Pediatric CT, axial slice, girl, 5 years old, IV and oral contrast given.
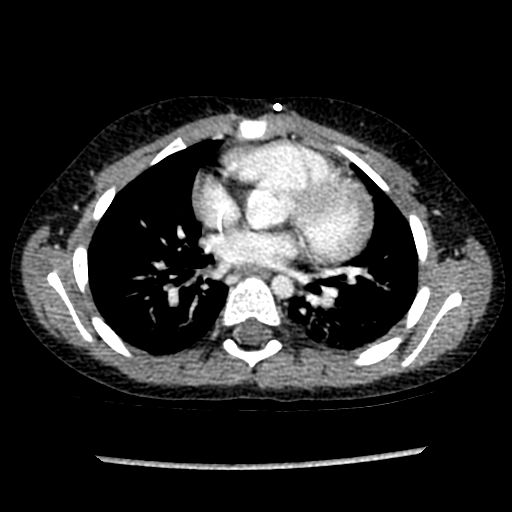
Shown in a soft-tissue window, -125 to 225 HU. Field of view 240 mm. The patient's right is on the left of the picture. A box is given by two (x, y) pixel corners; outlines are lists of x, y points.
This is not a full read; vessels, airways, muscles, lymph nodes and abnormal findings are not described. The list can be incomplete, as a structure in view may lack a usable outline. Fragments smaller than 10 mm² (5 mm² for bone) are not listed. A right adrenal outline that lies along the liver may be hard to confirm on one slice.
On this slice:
Right breast: outline (198, 96) (220, 98) (229, 106) (221, 111) (173, 125) (142, 141) (89, 176) (80, 177) (72, 169) (70, 163) (82, 150) (122, 119) (157, 104)
Right lung: outline (208, 140) (217, 141) (218, 145) (196, 169) (189, 190) (189, 205) (199, 227) (199, 234) (191, 241) (204, 264) (187, 267) (169, 265) (161, 258) (151, 259) (148, 263) (153, 270) (145, 269) (142, 273) (138, 271) (126, 277) (133, 282) (147, 281) (149, 288) (159, 288) (163, 293) (159, 305) (185, 316) (175, 326) (178, 335) (189, 326) (195, 328) (194, 313) (200, 298) (208, 295) (212, 283) (225, 287) (223, 302) (211, 324) (184, 347) (169, 348) (155, 337) (145, 345) (132, 341) (114, 328) (96, 303) (88, 268) (90, 245) (106, 211) (130, 183) (169, 156) with a hole (177, 223) (184, 226) (190, 250) (175, 250) (179, 244) (175, 237) with a hole (138, 289) (142, 290) (138, 296) (110, 301) with a hole (152, 302) (156, 305) (158, 327) (150, 332) (151, 323) (145, 311); (170, 268)-(190, 282); (180, 287)-(194, 310)
Heart: outline (277, 139) (295, 140) (331, 156) (346, 165) (366, 188) (372, 203) (373, 222) (365, 244) (352, 258) (325, 269) (296, 272) (226, 261) (206, 247) (192, 209) (198, 173) (223, 152)
Esophagus: (230, 267)-(272, 281)
Spinal canal: (234, 318)-(270, 346)
Left lung: outline (363, 175) (390, 201) (409, 228) (415, 248) (415, 291) (409, 306) (383, 335) (353, 349) (338, 349) (308, 338) (289, 318) (287, 307) (290, 299) (297, 296) (314, 308) (330, 308) (340, 297) (341, 285) (355, 286) (360, 279) (367, 280) (376, 289) (392, 290) (389, 281) (379, 281) (370, 271) (378, 261) (376, 256) (369, 259) (365, 255) (376, 225) (376, 204)
Left breast: outline (299, 97) (342, 101) (386, 118) (424, 149) (430, 159) (429, 170) (421, 171) (373, 145) (296, 112) (290, 103) (294, 98)
Skeleton: outline (52, 272) (55, 272) (59, 278) (79, 322) (90, 335) (90, 340) (85, 339) (80, 333) (69, 311) (69, 308) (55, 288) (48, 282) (47, 276); (73, 248)-(87, 289); (93, 189)-(114, 218); outline (95, 318) (100, 319) (117, 336) (127, 351) (127, 355) (124, 355) (116, 351) (103, 339) (93, 324); outline (178, 138) (181, 139) (185, 147) (169, 153) (155, 163) (152, 163) (154, 158) (160, 152); (224, 278)-(279, 324); outline (228, 339) (231, 340) (239, 350) (244, 352) (261, 351) (272, 340) (276, 340) (281, 346) (276, 352) (259, 359) (251, 366) (244, 359) (234, 356) (226, 350) (224, 347) (224, 342); (240, 121)-(265, 138); outline (339, 146) (351, 152) (363, 161) (383, 180) (387, 188) (383, 189) (379, 186) (359, 166) (346, 156) (338, 148); outline (393, 338) (397, 338) (399, 342) (395, 348) (384, 358) (371, 364) (359, 364) (357, 362) (362, 354) (372, 346); outline (456, 292) (461, 296) (461, 302) (459, 305) (450, 308) (438, 320) (427, 341) (416, 356) (407, 365) (402, 365) (402, 363) (419, 345) (447, 298) (451, 294); outline (424, 288) (426, 288) (429, 292) (427, 303) (417, 321) (412, 326) (409, 327) (409, 310) (418, 293); outline (411, 216) (414, 216) (419, 220) (425, 233) (427, 253) (423, 259) (420, 257) (418, 253) (412, 229) (410, 226)
Outer skin contour: outline (190, 95) (334, 98) (377, 112) (412, 135) (483, 217) (503, 263) (507, 281) (503, 306) (488, 336) (470, 360) (454, 373) (428, 385) (372, 399) (299, 403) (181, 402) (141, 398) (116, 391) (84, 376) (50, 352) (25, 323) (11, 290) (12, 251) (26, 215) (46, 187) (106, 126) (148, 104)